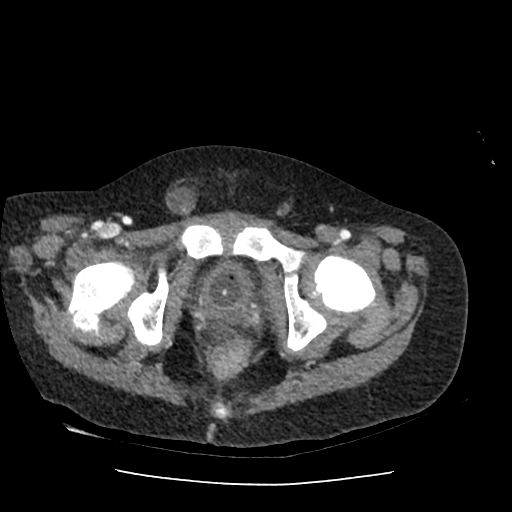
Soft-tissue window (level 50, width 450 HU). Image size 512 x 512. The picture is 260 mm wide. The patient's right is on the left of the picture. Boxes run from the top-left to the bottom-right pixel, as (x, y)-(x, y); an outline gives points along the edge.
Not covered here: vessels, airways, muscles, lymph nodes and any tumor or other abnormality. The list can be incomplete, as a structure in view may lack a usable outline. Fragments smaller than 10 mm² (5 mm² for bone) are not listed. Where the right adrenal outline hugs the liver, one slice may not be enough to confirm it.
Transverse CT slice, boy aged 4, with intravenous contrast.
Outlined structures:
Urinary bladder: outline (223, 261) (233, 261) (241, 264) (249, 272) (253, 286) (252, 300) (247, 313) (241, 320) (233, 323) (210, 317) (202, 310) (198, 301) (198, 287) (203, 275) (210, 267). The rectum is at (205, 335)-(254, 382). Right proximal femur: outline (108, 262) (122, 262) (130, 266) (134, 271) (133, 285) (117, 303) (98, 315) (96, 329) (79, 331) (74, 326) (68, 311) (76, 276) (88, 266). Left proximal femur: outline (328, 255) (348, 260) (365, 271) (375, 293) (375, 298) (370, 304) (354, 312) (338, 311) (324, 304) (322, 295) (314, 283) (313, 272). Other bones at outline (161, 271) (164, 272) (168, 285) (167, 297) (162, 314) (162, 337) (156, 344) (148, 345) (138, 340) (127, 314) (132, 302) (136, 298) (144, 292) (151, 294) (155, 291); (182, 225)-(222, 258); outline (247, 227) (265, 228) (271, 236) (282, 245) (294, 251) (302, 252) (303, 254) (297, 268) (291, 271) (285, 271) (283, 264) (276, 257) (271, 257) (266, 260) (258, 260) (250, 255) (234, 253) (233, 245) (236, 237); outline (294, 274) (297, 276) (297, 292) (299, 297) (306, 301) (312, 309) (324, 318) (326, 322) (325, 328) (299, 350) (293, 350) (287, 345) (289, 318) (284, 294) (284, 284) (286, 277). The skin surface is at outline (209, 145) (253, 148) (300, 160) (379, 200) (427, 218) (451, 238) (466, 274) (467, 322) (457, 369) (433, 403) (411, 415) (329, 439) (229, 449) (155, 439) (100, 427) (49, 400) (40, 391) (18, 349) (1, 300) (0, 240) (4, 207) (14, 197) (29, 192) (97, 188) (163, 154).